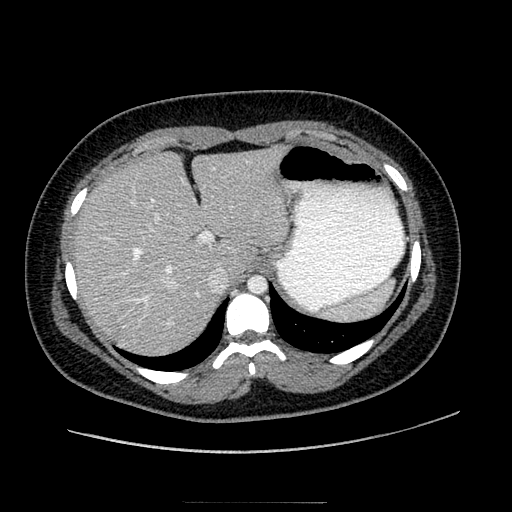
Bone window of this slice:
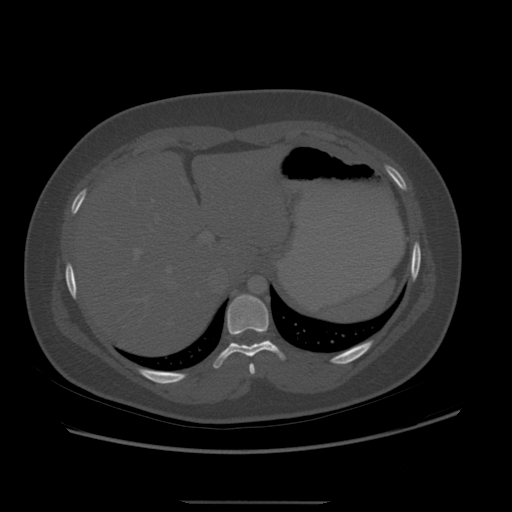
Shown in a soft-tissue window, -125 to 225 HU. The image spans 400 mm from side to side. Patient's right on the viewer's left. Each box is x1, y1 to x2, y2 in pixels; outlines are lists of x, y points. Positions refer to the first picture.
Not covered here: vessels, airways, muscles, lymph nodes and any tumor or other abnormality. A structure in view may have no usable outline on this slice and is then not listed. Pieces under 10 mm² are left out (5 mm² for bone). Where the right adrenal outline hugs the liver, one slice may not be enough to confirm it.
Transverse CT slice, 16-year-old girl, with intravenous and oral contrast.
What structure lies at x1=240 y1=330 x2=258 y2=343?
Spinal canal.
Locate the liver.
Outline [277, 146, 284, 148, 274, 162, 273, 171, 290, 218, 288, 236, 278, 243, 259, 247, 257, 255, 231, 285, 204, 329, 181, 349, 165, 355, 142, 355, 112, 342, 92, 319, 76, 272, 75, 229, 88, 194, 129, 164, 171, 151, 180, 157, 199, 204, 200, 194, 191, 171, 194, 157].
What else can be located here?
Right lung: outline [221, 306, 223, 306, 225, 310, 223, 312, 223, 326, 221, 328, 219, 340, 213, 350, 194, 365, 171, 370, 154, 369, 141, 365, 127, 357, 128, 354, 133, 354, 136, 356, 143, 356, 145, 358, 158, 358, 161, 356, 175, 354, 183, 350, 201, 336]
Left lung: outline [271, 290, 274, 290, 287, 306, 299, 314, 335, 324, 364, 322, 379, 316, 393, 304, 396, 304, 396, 307, 382, 327, 362, 341, 339, 351, 311, 351, 293, 345, 279, 333, 272, 317]
Spleen: outline [392, 278, 395, 279, 393, 291, 386, 303, 374, 314, 362, 319, 352, 321, 337, 321, 319, 315, 320, 312, 351, 302, 369, 294]
Stomach: outline [297, 144, 312, 144, 375, 168, 389, 187, 405, 235, 403, 254, 385, 281, 363, 295, 313, 314, 303, 310, 282, 291, 274, 270, 275, 260, 292, 236, 298, 199, 282, 186, 277, 164, 281, 155]
Bones: x1=65 y1=263 x2=76 y2=298; outline [84, 189, 86, 191, 85, 197, 78, 210, 74, 214, 71, 211, 72, 202, 75, 197]; x1=140 y1=369 x2=185 y2=384; outline [264, 340, 269, 340, 274, 344, 284, 355, 285, 358, 281, 359, 275, 352, 268, 350, 260, 350, 252, 356, 247, 356, 238, 351, 235, 351, 231, 353, 219, 367, 215, 368, 213, 366, 213, 363, 217, 357, 231, 342, 240, 345, 245, 344, 249, 346, 255, 343, 262, 342]; x1=227 y1=294 x2=268 y2=335; x1=248 y1=363 x2=255 y2=374; outline [368, 341, 371, 342, 368, 349, 354, 360, 346, 364, 337, 364, 331, 361, 331, 359, 335, 356]; outline [387, 165, 394, 168, 400, 174, 405, 182, 405, 189, 402, 189, 392, 179, 386, 171, 385, 166]; x1=410 y1=242 x2=420 y2=279
Skin surface: outline [238, 90, 310, 90, 344, 96, 384, 115, 423, 151, 449, 193, 459, 230, 459, 286, 445, 333, 425, 364, 400, 384, 368, 399, 312, 415, 244, 423, 198, 423, 151, 413, 95, 395, 59, 372, 43, 351, 30, 321, 24, 285, 24, 257, 28, 229, 38, 200, 68, 153, 92, 129, 112, 116, 168, 98]